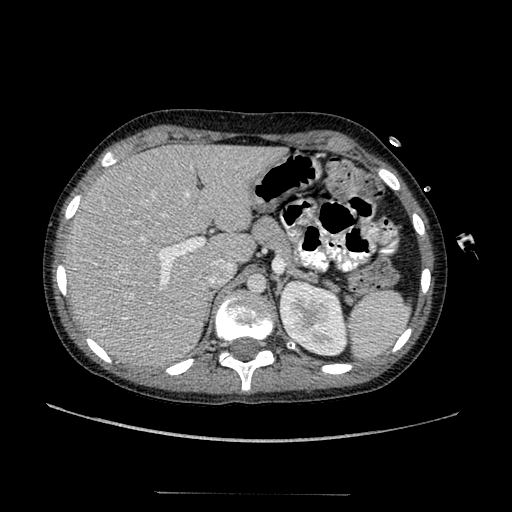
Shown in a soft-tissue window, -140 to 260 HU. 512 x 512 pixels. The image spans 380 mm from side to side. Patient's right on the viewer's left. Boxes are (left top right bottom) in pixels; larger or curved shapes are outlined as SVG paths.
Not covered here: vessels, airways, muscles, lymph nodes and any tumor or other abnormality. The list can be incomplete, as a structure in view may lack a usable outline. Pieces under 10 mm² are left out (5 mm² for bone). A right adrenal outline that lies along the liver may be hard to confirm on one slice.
Pediatric CT, axial slice, male aged 15, IV and oral contrast given.
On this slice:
Liver: outline M174 145L267 146L284 147L287 151L264 167L249 184L247 198L252 218L245 227L255 242V250L250 259L238 265L235 274L225 284L211 293L195 346L172 363L154 368H133L113 359L74 320L68 307L63 261L66 237L83 193L102 172L133 155Z; 182.5 cm²
Spinal canal: (230 336 259 359)
Stomach: outline M298 152L313 154L322 166V176L310 185L285 198L272 211L268 213L254 211L250 202V192L253 185L278 161Z; 14.6 cm²
Pancreas: outline M264 215L270 216L285 234L289 244L294 266L298 270L306 274L318 275L319 280L316 283L290 275L287 270L286 262L282 253L277 248L264 245L256 240L251 228L256 220Z; (322 278 340 292); (342 292 354 305); 8.7 cm²
Left adrenal gland: (269 274 288 297)
Small intestine: outline M322 190L334 199L359 197L374 203L377 217L388 216L399 228L400 242L396 251L392 255L376 251L365 264L348 271L329 265L323 273H317L298 265L279 212L287 202L309 198Z; 39.0 cm²
Left kidney: outline M292 281L307 282L337 295L347 337V342L339 353L321 355L310 351L295 341L284 329L279 302L285 286Z; 21.4 cm²
Large intestine: (326 155 384 198); (347 256 400 298); 17.6 cm²
Spleen: outline M381 290H396L406 301L410 299L409 317L400 335L386 349L370 357L355 360L351 354L348 317L362 297Z; 18.0 cm²
Bones: (56 266 66 293); (66 196 79 217); outline M88 339L95 342L106 353L109 358V361L102 359L92 350L87 342Z; (102 153 114 165); outline M188 359L192 360V362L185 371L175 375H172L167 371L169 367Z; outline M227 300H229L227 305L230 308L243 307L245 309L242 314H239L236 317V321L238 323L250 326L257 320L267 318L271 322V330L269 333L261 339L246 335L234 339H225L221 337L216 330V315L221 305Z; outline M265 350L271 353L273 356V360L271 363L257 367L253 371L249 387L247 389H244L242 387V380L239 374L233 368L223 365L220 361V356L226 353L234 359L246 363L253 360L260 352Z; (322 364 350 374); outline M381 170H386L394 175L399 183V187L397 189L391 187L380 176L379 172Z; (394 330 410 350); (413 214 423 233); (421 269 429 291)
Skin surface: outline M179 108L333 114L363 126L392 147L427 196L443 234L447 261L445 295L437 323L417 357L393 381L365 395L314 403L185 405L125 391L83 368L67 351L52 323L44 292V245L54 206L78 168L109 134L144 114Z